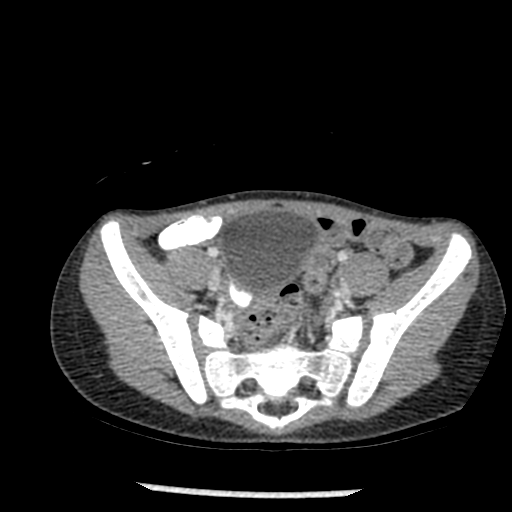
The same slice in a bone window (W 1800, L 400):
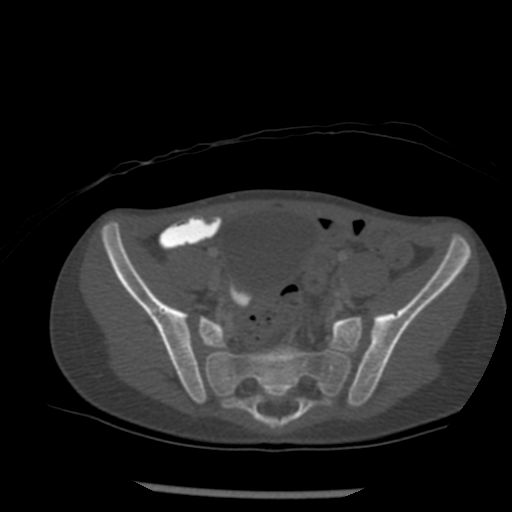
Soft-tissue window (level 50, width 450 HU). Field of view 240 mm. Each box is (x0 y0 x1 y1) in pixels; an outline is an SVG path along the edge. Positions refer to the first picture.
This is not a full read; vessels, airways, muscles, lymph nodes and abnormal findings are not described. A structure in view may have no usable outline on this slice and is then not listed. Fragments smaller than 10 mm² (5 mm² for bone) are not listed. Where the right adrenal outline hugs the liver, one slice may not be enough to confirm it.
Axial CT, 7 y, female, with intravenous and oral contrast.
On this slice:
The small intestine is at (158 215 220 250); (225 280 253 309); about 4.6 cm² on this slice. Urinary bladder at outline M263 210L291 211L306 216L319 230V243L285 283L262 292L242 291L234 285L226 271L219 250L220 231L232 218Z; about 14.1 cm² on this slice. Large intestine at outline M316 214L362 217L377 222L404 238L412 248L413 257L405 266L394 270L376 252L358 241L342 245L336 251V265L330 270L322 293L307 301L299 317L266 345L255 348L242 345L236 335L234 316L244 312L257 297L289 284L315 255L324 240V233L314 217Z; about 15.7 cm² on this slice. Skeleton: outline M111 221L117 222L128 257L152 292L164 303L188 315L186 322L191 344L206 393L202 403L193 400L185 390L156 326L116 277L101 238L102 227Z; (198 316 226 348); outline M355 316L361 317V337L356 349L347 354L351 366L341 388L329 398V405L318 403L282 427L271 428L243 409L223 407L207 380L205 362L212 352L225 350L245 355L290 346L303 352L319 353L329 347L332 323Z with a hole M302 375L315 378L327 396L319 402L298 397L295 399L298 409L279 420L256 409L263 400L260 394L243 400L233 394L242 379L253 377L271 398L279 397Z; outline M453 234L460 235L469 245L471 255L467 263L456 278L403 332L372 394L362 404L350 405L347 401L348 391L370 343L373 317L380 313H395L421 289L441 262Z. The outer skin contour is at outline M249 190L316 192L396 214L451 218L475 233L496 270L505 308L487 363L457 409L423 425L358 442L222 444L177 437L121 420L95 407L73 387L54 354L50 316L60 272L90 226L115 210L166 208Z.